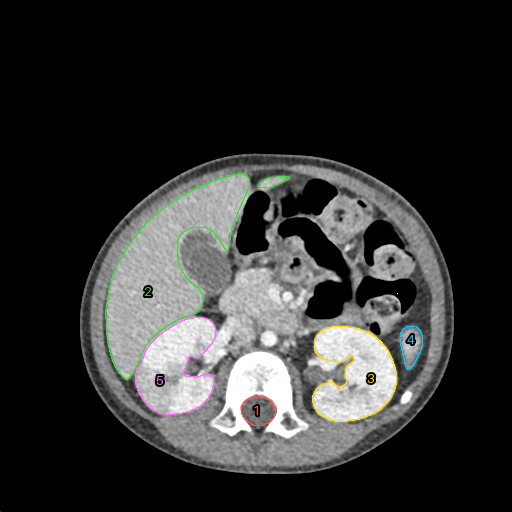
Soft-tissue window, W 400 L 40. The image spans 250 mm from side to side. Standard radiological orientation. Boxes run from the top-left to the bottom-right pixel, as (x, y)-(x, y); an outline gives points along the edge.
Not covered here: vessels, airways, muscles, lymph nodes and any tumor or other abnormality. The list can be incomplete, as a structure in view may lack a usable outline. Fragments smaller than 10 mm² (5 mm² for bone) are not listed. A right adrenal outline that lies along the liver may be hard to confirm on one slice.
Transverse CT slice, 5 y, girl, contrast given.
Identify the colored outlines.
1: spinal canal
2: liver
3: left kidney
4: spleen
5: right kidney
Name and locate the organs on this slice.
| Label | Position |
|---|---|
| Liver | outline (239, 173) (248, 177) (249, 187) (231, 228) (227, 251) (214, 233) (205, 227) (187, 229) (177, 241) (179, 266) (202, 294) (200, 308) (159, 331) (147, 343) (132, 374) (125, 379) (110, 355) (105, 317) (110, 281) (120, 257) (144, 224) (166, 205) (203, 184); (258, 176)-(289, 188) |
| Right kidney | outline (193, 317) (209, 319) (215, 327) (215, 337) (199, 357) (190, 356) (187, 359) (183, 373) (186, 376) (210, 374) (213, 376) (213, 388) (208, 398) (195, 409) (175, 414) (159, 413) (150, 408) (139, 394) (135, 383) (136, 370) (146, 348) (159, 334) (177, 322) |
| Gallbladder | (179, 229)-(230, 292) |
| Duodenum | (219, 284)-(245, 312); (257, 311)-(298, 334) |
| Large intestine | outline (310, 177) (332, 183) (347, 196) (365, 199) (375, 216) (387, 218) (394, 225) (415, 255) (411, 276) (417, 286) (416, 301) (382, 336) (367, 329) (353, 298) (356, 283) (363, 273) (360, 236) (355, 235) (343, 243) (335, 241) (314, 216) (310, 202) (299, 189) (294, 191) (298, 213) (272, 226) (271, 249) (256, 256) (245, 268) (240, 269) (234, 264) (234, 233) (249, 192) (259, 189) (275, 195) (283, 187) (299, 184) |
| Pancreas | outline (244, 271) (260, 271) (266, 273) (269, 276) (268, 295) (272, 300) (280, 305) (280, 308) (262, 312) (255, 317) (247, 312) (246, 297) (235, 280) (236, 273) |
| Spinal canal | (241, 396)-(275, 425) |
| Small intestine | outline (297, 192) (309, 204) (314, 220) (358, 268) (351, 297) (362, 324) (333, 324) (312, 331) (300, 328) (298, 312) (306, 300) (312, 277) (307, 275) (295, 283) (285, 281) (279, 274) (280, 259) (273, 252) (274, 226) (300, 214) |
| Left kidney | outline (331, 326) (348, 326) (369, 332) (382, 342) (392, 358) (396, 371) (394, 391) (390, 399) (370, 415) (335, 421) (320, 415) (314, 408) (312, 395) (315, 389) (327, 382) (343, 385) (346, 382) (345, 368) (353, 360) (351, 355) (340, 362) (330, 361) (315, 352) (316, 335) |
| Spleen | (400, 325)-(422, 369) |
| Bones | outline (256, 351) (276, 356) (285, 366) (289, 376) (294, 413) (307, 425) (303, 431) (289, 437) (267, 431) (277, 407) (271, 398) (260, 393) (247, 397) (240, 405) (240, 413) (249, 426) (249, 431) (241, 429) (230, 435) (212, 424) (226, 403) (228, 379) (235, 363) (244, 355); (401, 391)-(411, 403) |
| Skin surface | outline (247, 153) (315, 156) (347, 164) (377, 178) (402, 195) (421, 215) (439, 245) (449, 273) (454, 310) (453, 338) (449, 359) (436, 389) (419, 412) (390, 438) (354, 459) (322, 470) (240, 473) (203, 467) (174, 457) (137, 436) (110, 411) (96, 391) (82, 355) (80, 307) (84, 287) (100, 248) (115, 226) (144, 197) (178, 174) (217, 158) |